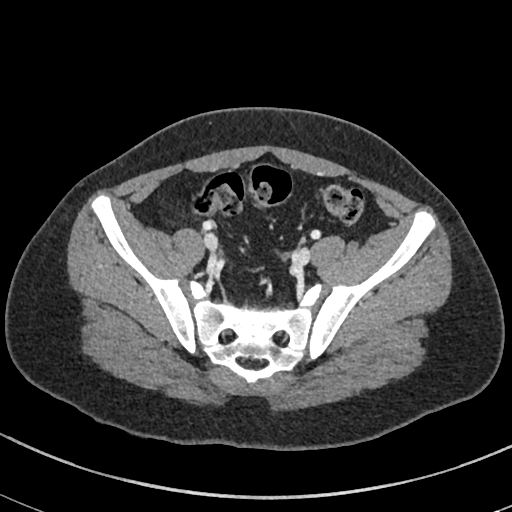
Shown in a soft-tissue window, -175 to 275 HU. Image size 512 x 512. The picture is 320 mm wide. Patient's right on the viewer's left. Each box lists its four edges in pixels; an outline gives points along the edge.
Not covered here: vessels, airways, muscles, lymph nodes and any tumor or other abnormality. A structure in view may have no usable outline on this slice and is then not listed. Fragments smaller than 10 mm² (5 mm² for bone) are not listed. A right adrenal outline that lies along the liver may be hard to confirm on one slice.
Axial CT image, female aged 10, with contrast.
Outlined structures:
Large intestine: outline (259, 162) (277, 164) (292, 173) (293, 190) (285, 201) (270, 207) (255, 208) (247, 193) (242, 211) (236, 215) (204, 217) (192, 211) (193, 197) (212, 174) (223, 170) (234, 170) (242, 175) (247, 184) (252, 165); left=322, top=184, right=365, bottom=225
Skeleton: outline (101, 195) (109, 198) (114, 217) (127, 244) (146, 269) (159, 279) (176, 279) (178, 281) (177, 284) (187, 301) (193, 323) (195, 343) (193, 352) (189, 351) (177, 338) (149, 284) (116, 251) (110, 242) (92, 207) (92, 202); left=190, top=281, right=207, bottom=299; outline (316, 284) (321, 286) (319, 295) (311, 305) (305, 307) (311, 314) (307, 340) (301, 350) (302, 355) (290, 369) (278, 370) (268, 377) (249, 382) (226, 365) (214, 363) (204, 350) (194, 314) (198, 302) (207, 300) (241, 310) (264, 312) (296, 310) (301, 307) (300, 302) (306, 292) with a hole (226, 327) (232, 328) (238, 335) (227, 348) (217, 342) (218, 333) with a hole (279, 329) (284, 329) (290, 335) (287, 348) (272, 347) (269, 338) with a hole (238, 355) (265, 357) (270, 363) (258, 371) (245, 370) (234, 361); outline (421, 211) (428, 213) (435, 224) (414, 254) (399, 269) (370, 288) (354, 304) (325, 349) (318, 356) (312, 358) (310, 356) (310, 338) (314, 322) (333, 287) (357, 285) (375, 273) (395, 253) (407, 235) (415, 215)
Outer skin contour: outline (247, 106) (309, 110) (357, 124) (396, 149) (454, 206) (489, 268) (503, 312) (505, 334) (501, 359) (490, 381) (477, 394) (397, 431) (351, 447) (284, 453) (226, 445) (169, 445) (136, 437) (91, 419) (33, 385) (18, 370) (2, 332) (2, 313) (12, 276) (25, 248) (59, 202) (87, 175) (162, 128) (203, 112)